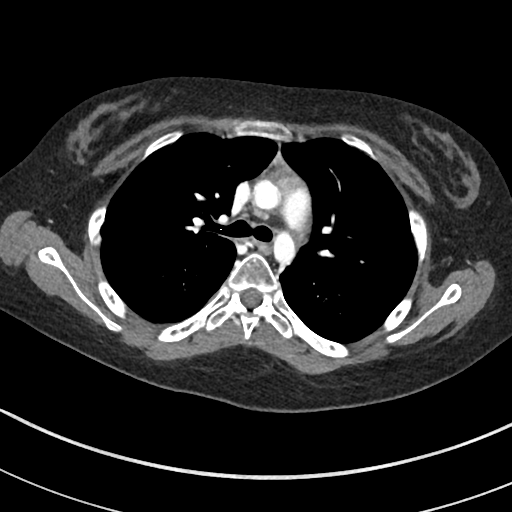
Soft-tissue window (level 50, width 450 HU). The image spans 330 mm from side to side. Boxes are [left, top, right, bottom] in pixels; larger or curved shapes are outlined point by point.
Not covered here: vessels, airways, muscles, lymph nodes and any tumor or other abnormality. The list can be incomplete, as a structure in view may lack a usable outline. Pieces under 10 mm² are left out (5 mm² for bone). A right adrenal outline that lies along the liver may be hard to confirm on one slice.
Pediatric CT, axial slice, 11 y, girl, with contrast.
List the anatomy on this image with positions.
Right breast: outline 167,79 193,80 205,86 211,95 136,131 90,169 76,172 62,166 58,139 66,119 76,108 113,90; 29.1 cm²
Right lung: outline 201,133 222,140 254,137 274,143 276,149 269,162 256,175 235,186 229,211 215,217 209,215 220,226 229,226 239,220 252,230 264,226 271,237 264,241 252,233 241,236 219,233 235,248 233,264 221,284 189,316 178,321 151,321 136,312 110,284 102,266 102,227 114,195 139,165 182,137 with a hole 194,191 207,199 204,202 198,202 193,195 with a hole 195,215 206,223 196,234 183,227 190,225; 86.7 cm²
Spinal canal: outline 251,288 257,290 260,293 261,299 259,304 253,307 248,307 242,302 241,296 245,290
Esophagus: [256, 243, 271, 255]
Left lung: outline 316,138 340,140 380,166 405,204 417,256 413,279 401,300 376,329 347,343 327,339 313,331 288,304 280,283 280,275 310,240 313,224 308,185 285,160 282,147 287,143 302,143 with a hole 324,225 333,226 330,234 321,233 with a hole 322,248 328,249 332,255 320,256 317,252; 81.0 cm²
Left breast: outline 398,110 424,111 447,120 465,133 486,156 495,174 496,193 491,207 480,219 470,222 450,213 422,169 372,128 379,115; 30.7 cm²
Bones: outline 45,247 52,247 57,252 61,262 79,290 109,320 117,324 120,327 120,329 110,329 106,325 101,316 79,296 66,274 58,267 43,262 39,258 38,252; outline 102,208 105,209 105,213 103,216 103,221 97,232 100,239 99,242 95,243 90,240 88,234 88,227 92,215; outline 101,282 105,282 114,291 122,302 124,307 123,316 114,313 104,301 99,290 99,284; outline 174,132 179,132 180,135 173,141 158,147 146,155 146,150 151,144 160,138; outline 251,254 261,256 271,273 277,277 277,287 266,293 272,299 280,290 285,303 306,327 318,336 342,345 347,351 346,355 334,357 319,352 295,333 293,328 291,335 285,337 263,315 257,317 256,325 246,338 241,316 255,317 257,314 253,311 262,303 264,296 263,292 252,286 237,292 245,312 234,311 214,328 208,330 204,324 177,341 159,339 166,328 199,312 224,286 228,289 229,296 206,316 205,322 225,306 235,291 228,280 236,266 with a hole 273,301 292,323 291,327 273,308; outline 255,122 278,122 288,128 287,134 281,138 271,137 267,135 258,135 255,133 244,135 236,134 235,128 239,124; [342, 134, 372, 155]; outline 404,300 410,301 410,307 407,313 394,328 390,330 387,329 385,325 387,318 392,311; outline 453,283 457,284 461,289 460,296 454,302 436,308 400,338 391,342 387,339 389,336 405,330 416,322 441,299 445,291; outline 411,212 416,214 422,220 425,228 426,247 424,255 421,259 416,238 411,228
Skin surface: outline 166,76 209,76 285,86 372,92 432,110 464,129 485,148 510,186 510,339 459,373 403,397 343,409 272,413 244,409 146,383 95,361 1,311 1,174 19,163 59,118 83,100 117,86